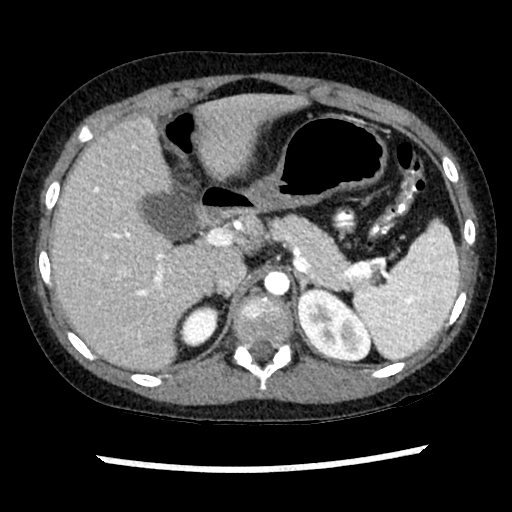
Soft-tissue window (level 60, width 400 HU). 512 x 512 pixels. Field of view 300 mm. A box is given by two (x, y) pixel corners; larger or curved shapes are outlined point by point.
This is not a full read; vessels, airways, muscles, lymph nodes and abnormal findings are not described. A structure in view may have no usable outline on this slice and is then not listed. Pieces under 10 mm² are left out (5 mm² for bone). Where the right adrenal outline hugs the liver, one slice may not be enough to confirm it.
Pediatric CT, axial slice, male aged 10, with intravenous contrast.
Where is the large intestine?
At (158, 109)-(196, 158); outline (400, 141) (411, 142) (416, 153) (421, 158) (427, 187) (415, 199) (404, 218) (370, 251) (365, 245) (368, 229) (400, 186) (401, 173) (394, 155) (394, 147); 14.6 cm².
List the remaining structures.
- Liver: outline (137, 113) (145, 114) (151, 120) (173, 183) (171, 188) (146, 191) (137, 198) (135, 210) (141, 221) (154, 234) (173, 245) (199, 238) (213, 246) (234, 246) (246, 267) (245, 275) (233, 291) (213, 286) (179, 317) (175, 327) (177, 355) (168, 365) (157, 370) (125, 367) (95, 352) (65, 313) (56, 293) (52, 271) (54, 223) (70, 172) (84, 151) (104, 131); outline (241, 93) (295, 94) (306, 97) (309, 103) (265, 122) (257, 131) (253, 154) (246, 168) (234, 177) (214, 179) (200, 160) (195, 106) (200, 102); 113.1 cm²
- Gallbladder: (138, 191)-(200, 240); 8.4 cm²
- Right kidney: (179, 305)-(219, 346); 4.2 cm²
- Stomach: outline (323, 115) (355, 120) (383, 139) (387, 147) (387, 162) (377, 181) (334, 193) (307, 206) (231, 216) (215, 223) (205, 218) (199, 200) (206, 186) (239, 188) (272, 172) (290, 133) (304, 121); 35.8 cm²
- Right adrenal gland: (206, 288)-(230, 297)
- Spinal canal: (249, 338)-(274, 360)
- Pancreas: outline (282, 213) (301, 215) (324, 230) (340, 248) (349, 264) (343, 271) (347, 277) (352, 279) (372, 277) (371, 264) (374, 263) (380, 267) (379, 280) (369, 285) (340, 291) (325, 287) (310, 273) (312, 266) (299, 249) (295, 247) (290, 251) (286, 243) (277, 241) (270, 235) (268, 218); 12.4 cm²
- Left adrenal gland: (293, 269)-(321, 291)
- Left kidney: outline (311, 289) (325, 290) (335, 295) (359, 318) (370, 338) (369, 351) (363, 358) (348, 360) (332, 357) (321, 352) (310, 342) (299, 320) (297, 303) (300, 296); 12.6 cm²
- Small intestine: (329, 205)-(358, 234); 2.5 cm²
- Spleen: outline (436, 217) (447, 224) (457, 254) (459, 282) (454, 301) (440, 327) (421, 348) (408, 356) (388, 359) (381, 354) (356, 312) (352, 297) (362, 288) (384, 285) (390, 270); 30.2 cm²
- Bones: (39, 252)-(50, 282); (45, 182)-(59, 208); (68, 333)-(93, 359); (79, 127)-(92, 141); (131, 374)-(160, 386); outline (285, 345) (289, 348) (290, 359) (265, 379) (265, 387) (263, 389) (261, 387) (262, 380) (246, 367) (239, 364) (234, 357) (236, 350) (240, 346) (245, 346) (248, 353) (251, 356) (250, 362) (263, 371) (267, 366) (274, 362) (274, 356) (279, 351) (279, 349); (242, 302)-(266, 318); (373, 362)-(403, 377); (443, 157)-(457, 181); (450, 293)-(465, 323); (464, 220)-(475, 243)
- Skin surface: outline (185, 50) (311, 51) (367, 58) (414, 80) (453, 118) (474, 151) (489, 188) (497, 251) (493, 282) (477, 332) (456, 367) (434, 388) (381, 411) (334, 421) (278, 425) (190, 422) (127, 413) (97, 403) (79, 392) (47, 358) (24, 313) (12, 258) (12, 210) (26, 159) (49, 117) (84, 83) (132, 60)